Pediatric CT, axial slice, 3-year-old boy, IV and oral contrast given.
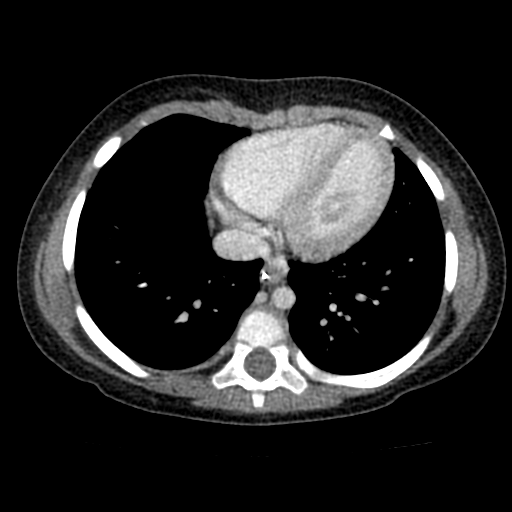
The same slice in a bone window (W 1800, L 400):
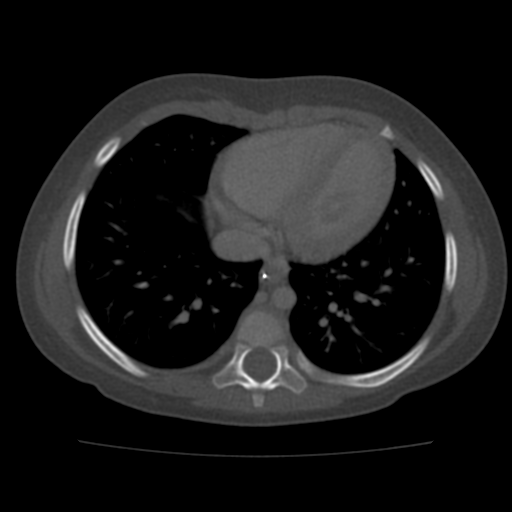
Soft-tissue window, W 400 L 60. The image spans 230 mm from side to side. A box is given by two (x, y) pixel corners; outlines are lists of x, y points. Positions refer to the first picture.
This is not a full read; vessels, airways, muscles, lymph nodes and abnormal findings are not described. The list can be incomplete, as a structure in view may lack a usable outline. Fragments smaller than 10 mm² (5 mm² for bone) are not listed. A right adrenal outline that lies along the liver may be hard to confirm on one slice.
On this slice:
Spinal canal: (245, 348)-(275, 378)
Right lung: outline (177, 114) (245, 132) (216, 154) (204, 191) (198, 199) (212, 252) (225, 261) (258, 261) (260, 266) (257, 289) (252, 299) (239, 314) (228, 337) (210, 355) (183, 367) (156, 367) (125, 352) (92, 317) (78, 286) (76, 244) (82, 210) (106, 164) (142, 130) with a hole (196, 298) (202, 301) (201, 307) (191, 312) (187, 322) (177, 323) (175, 318) (179, 312)
Left lung: outline (403, 162) (409, 163) (422, 178) (433, 199) (439, 221) (443, 239) (443, 272) (437, 304) (419, 337) (393, 360) (367, 371) (332, 371) (311, 360) (292, 334) (290, 316) (298, 295) (290, 282) (290, 273) (300, 264) (326, 266) (338, 280) (348, 279) (349, 276) (336, 264) (344, 268) (348, 264) (346, 255) (372, 232) (383, 217) (394, 192) (398, 167) with a hole (381, 282) (388, 283) (392, 291) (381, 295) (380, 306) (359, 304) (352, 298) (356, 289) (371, 292) with a hole (331, 300) (350, 310) (360, 334) (343, 321) (335, 320) (332, 332) (336, 339) (328, 342) (325, 330) (317, 320)
Heart: outline (326, 121) (361, 126) (384, 140) (390, 148) (394, 176) (386, 202) (369, 229) (342, 251) (316, 260) (284, 253) (229, 230) (220, 217) (214, 198) (215, 166) (223, 153) (234, 144) (265, 130)
Esophagus: (260, 264)-(280, 285)
Skeleton: outline (82, 191) (84, 192) (84, 200) (79, 213) (75, 231) (73, 258) (70, 268) (67, 269) (64, 265) (62, 256) (63, 235) (71, 207) (79, 193); outline (79, 306) (85, 311) (102, 334) (140, 369) (145, 372) (146, 375) (135, 375) (124, 369) (98, 347) (88, 335) (80, 322) (76, 310); (94, 137)-(120, 166); outline (255, 312) (270, 316) (276, 322) (283, 335) (283, 344) (288, 351) (288, 363) (305, 381) (306, 386) (301, 392) (295, 393) (282, 385) (271, 390) (252, 390) (239, 384) (220, 388) (214, 384) (212, 380) (214, 376) (234, 355) (242, 325) (247, 317) with a hole (256, 345) (268, 347) (276, 359) (275, 371) (261, 382) (255, 380) (243, 369) (245, 356); (252, 393)-(263, 406); outline (425, 338) (429, 339) (425, 348) (411, 365) (395, 377) (375, 387) (354, 387) (320, 380) (302, 369) (296, 359) (297, 353) (300, 352) (316, 370) (332, 377) (354, 376) (374, 372) (389, 366) (405, 356); (380, 126)-(393, 138); (417, 159)-(444, 199); (445, 232)-(458, 291)
Outer skin contour: outline (180, 74) (352, 78) (395, 94) (428, 118) (457, 149) (480, 182) (495, 213) (510, 261) (507, 295) (497, 323) (482, 349) (454, 373) (378, 409) (348, 417) (281, 425) (232, 425) (137, 409) (107, 396) (52, 362) (31, 337) (18, 300) (18, 251) (31, 207) (60, 157) (105, 106) (139, 84)